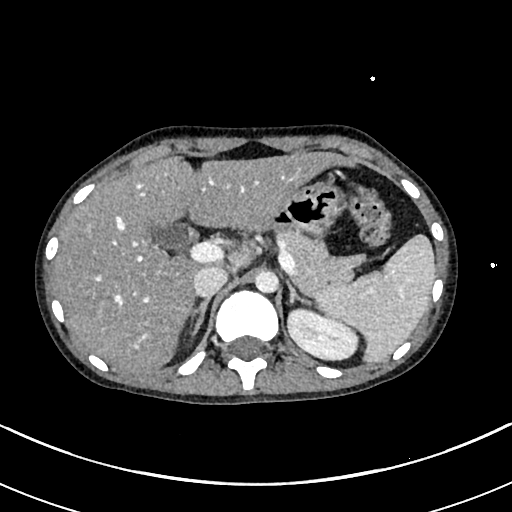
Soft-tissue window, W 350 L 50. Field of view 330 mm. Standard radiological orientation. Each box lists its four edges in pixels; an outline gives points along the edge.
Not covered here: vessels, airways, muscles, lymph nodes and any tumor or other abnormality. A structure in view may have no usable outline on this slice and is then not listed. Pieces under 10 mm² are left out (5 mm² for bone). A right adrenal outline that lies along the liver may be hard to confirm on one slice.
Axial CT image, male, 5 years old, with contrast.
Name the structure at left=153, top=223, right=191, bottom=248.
Gallbladder.
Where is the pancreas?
Outline (284, 231) (295, 231) (323, 243) (328, 253) (333, 257) (362, 254) (365, 259) (351, 269) (353, 277) (349, 281) (322, 291) (313, 297) (308, 296) (301, 292) (292, 280) (292, 275) (296, 270) (295, 263) (283, 244) (276, 238) (278, 232); 12.6 cm².
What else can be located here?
- Spinal canal: left=232, top=337, right=261, bottom=359
- Liver: outline (309, 152) (338, 154) (352, 161) (353, 166) (338, 164) (320, 170) (274, 212) (253, 223) (207, 226) (196, 223) (186, 214) (154, 224) (151, 241) (165, 252) (170, 261) (176, 255) (200, 263) (221, 257) (224, 260) (223, 267) (204, 267) (193, 275) (194, 301) (177, 333) (168, 361) (146, 367) (122, 365) (95, 355) (81, 343) (61, 301) (55, 266) (66, 222) (91, 195) (124, 174) (171, 157) (180, 157) (197, 171) (206, 161) (250, 160); left=229, top=247, right=242, bottom=259; 121.5 cm²
- Spleen: outline (418, 235) (428, 238) (434, 262) (431, 288) (423, 313) (410, 334) (391, 353) (376, 361) (365, 361) (367, 344) (363, 334) (345, 321) (322, 311) (315, 298) (374, 270) (381, 273) (385, 263); 32.0 cm²
- Stomach: outline (317, 183) (331, 184) (337, 187) (344, 196) (343, 207) (323, 238) (297, 227) (264, 231) (251, 231) (244, 228) (245, 226) (259, 224) (271, 217) (300, 191); 11.7 cm²
- Large intestine: left=348, top=182, right=391, bottom=246; 8.1 cm²
- Right adrenal gland: outline (204, 299) (209, 300) (206, 304) (204, 316) (199, 328) (192, 336) (189, 333) (191, 317) (198, 305); 1.6 cm²
- Left adrenal gland: outline (286, 278) (288, 279) (296, 293) (301, 298) (310, 300) (312, 302) (311, 305) (305, 304) (295, 297) (293, 298) (293, 302) (290, 303) (290, 290) (286, 282)
- Left kidney: outline (296, 309) (310, 310) (350, 328) (358, 337) (358, 343) (353, 353) (343, 359) (322, 359) (300, 347) (290, 336) (286, 325) (288, 314); 10.8 cm²
- Bones: left=46, top=238, right=57, bottom=259; left=52, top=300, right=63, bottom=321; left=73, top=184, right=93, bottom=203; left=89, top=355, right=107, bottom=370; outline (201, 351) (204, 353) (204, 356) (196, 369) (190, 374) (180, 373) (180, 367); left=216, top=290, right=277, bottom=342; outline (234, 357) (245, 362) (249, 362) (260, 357) (266, 362) (266, 366) (264, 368) (259, 369) (255, 373) (253, 386) (250, 389) (244, 389) (242, 379) (239, 373) (235, 369) (230, 368) (228, 366) (228, 362); left=317, top=366, right=341, bottom=378; left=393, top=343, right=410, bottom=359; left=402, top=180, right=419, bottom=198; left=431, top=223, right=443, bottom=240; left=432, top=280, right=442, bottom=301
- Skin surface: outline (307, 124) (339, 124) (366, 133) (411, 169) (441, 204) (455, 238) (457, 282) (449, 317) (425, 356) (402, 374) (354, 393) (321, 399) (235, 405) (203, 405) (139, 395) (105, 387) (78, 371) (50, 336) (40, 313) (34, 284) (38, 244) (50, 214) (64, 193) (82, 175) (119, 148) (158, 128)